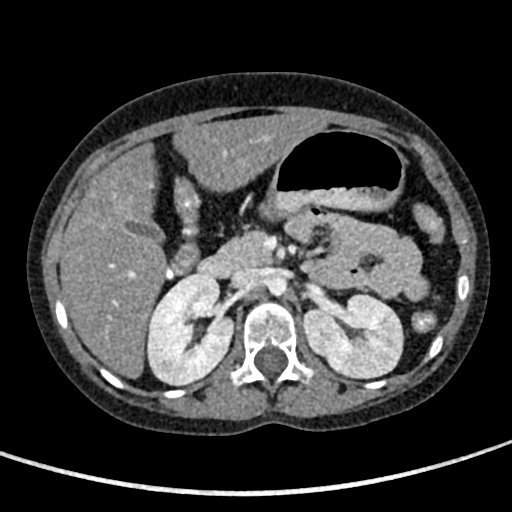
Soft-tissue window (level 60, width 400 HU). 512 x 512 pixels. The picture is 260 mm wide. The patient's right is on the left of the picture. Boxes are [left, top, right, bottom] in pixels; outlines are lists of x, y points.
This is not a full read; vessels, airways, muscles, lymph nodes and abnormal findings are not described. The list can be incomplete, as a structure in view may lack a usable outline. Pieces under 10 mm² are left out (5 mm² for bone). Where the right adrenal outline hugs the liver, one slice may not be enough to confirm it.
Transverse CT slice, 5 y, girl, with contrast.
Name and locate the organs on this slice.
- Liver: outline 147,142 153,144 156,163 152,221 126,216 118,227 131,238 158,245 165,256 165,264 161,287 147,319 142,372 131,378 104,363 76,330 62,290 60,254 68,220 89,183 116,158; outline 277,114 310,116 324,120 326,124 293,141 267,168 231,191 221,192 201,186 189,172 188,162 172,144 177,132 191,126
- Gallbladder: [121, 218, 164, 242]
- Right kidney: outline 192,274 205,274 214,279 219,296 194,323 187,347 200,342 216,323 226,317 232,323 232,330 225,355 210,372 191,383 171,385 159,379 150,368 148,330 152,316 166,294
- Large intestine: outline 177,173 192,180 202,200 198,209 200,215 198,219 199,235 197,241 201,250 201,257 194,269 189,273 165,280 164,269 166,264 177,253 181,244 183,221 176,211 172,197 173,178; [411, 309, 437, 333]; [412, 201, 445, 245]
- Duodenum: [197, 256, 233, 278]
- Pancreas: [216, 231, 273, 266]
- Spinal canal: [254, 346, 286, 377]
- Stomach: outline 323,129 356,130 394,146 405,165 405,180 396,202 386,212 352,211 306,203 280,222 264,219 257,212 257,206 282,155 298,140
- Small intestine: outline 306,205 384,225 409,236 422,255 418,271 429,282 428,294 413,302 403,291 385,299 366,284 332,289 312,283 300,265 327,255 331,229 325,224 316,225 305,243 284,229 285,222 with a hole 367,253 382,260 367,271 360,264 361,257
- Left kidney: outline 356,294 371,296 386,305 396,315 402,329 402,348 396,364 386,373 370,378 351,377 335,370 323,355 311,347 304,327 305,314 309,310 319,309 331,315 351,339 361,340 368,333 368,327 346,303
- Skeleton: [56, 302, 67, 327]; [101, 369, 122, 387]; [165, 390, 183, 397]; outline 270,303 282,307 290,315 295,334 295,355 299,363 310,369 312,373 304,382 298,379 279,381 279,377 288,365 288,357 276,344 270,346 264,344 253,358 253,364 263,379 236,384 231,373 243,365 246,356 244,345 246,320 255,308; [366, 381, 384, 388]; [430, 337, 441, 356]; [458, 276, 468, 299]
- Outer skin contour: outline 274,71 329,76 375,90 414,113 445,144 471,183 487,228 489,290 481,325 461,364 435,394 407,411 364,427 317,433 267,425 217,438 162,435 136,429 88,399 64,374 44,342 34,316 26,273 28,240 34,215 47,186 75,146 97,123 126,102 193,78 233,72